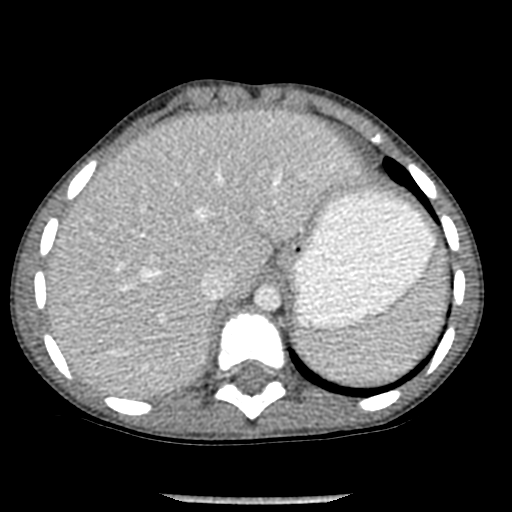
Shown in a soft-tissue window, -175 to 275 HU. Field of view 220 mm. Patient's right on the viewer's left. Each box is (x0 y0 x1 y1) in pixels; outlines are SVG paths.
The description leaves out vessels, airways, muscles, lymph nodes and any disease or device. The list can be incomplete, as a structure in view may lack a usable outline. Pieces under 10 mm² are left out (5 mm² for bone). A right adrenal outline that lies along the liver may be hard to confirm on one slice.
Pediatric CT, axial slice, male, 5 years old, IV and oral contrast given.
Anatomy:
- Spinal canal: (235 360 268 390)
- Left lung: outline M292 354H294L314 374L329 383L345 388L384 389L366 396L349 395L331 391L304 377L293 362Z; outline M385 158H391L408 172L413 181L426 197L430 206L429 209L409 189L391 178L384 168L383 162Z; about 2.8 cm² on this slice
- Liver: outline M236 109L296 111L323 119L361 156L366 166L365 176L333 186L303 226L279 245L260 268L245 275L219 301L211 323L205 367L195 381L161 402L131 399L95 389L74 371L65 358L48 312L50 258L64 216L98 172L148 129L181 116Z; about 103.1 cm² on this slice
- Spleen: outline M440 245L446 253L448 265L445 311L430 347L409 369L387 383L358 386L333 381L303 359L292 341V328L336 332L380 318L424 278Z; about 17.3 cm² on this slice
- Stomach: outline M350 184H383L407 195L433 224L438 235L437 248L418 281L377 317L347 328L318 330L299 327L292 320L287 273L280 266V254L304 232L323 201L338 188Z; about 30.9 cm² on this slice
- Skeleton: (34 272 46 308); (40 218 58 254); (44 335 70 377); (67 161 95 198); (106 397 149 415); outline M272 382H278L283 388L284 393L268 404L254 418L248 417L237 406L228 401L219 399L216 396L220 388L226 385H233L242 394L252 397L261 394L265 387Z; outline M240 313L262 315L275 327L282 346L283 364L281 366L274 367L257 359L248 358L227 369L220 367L218 356L221 352L222 330L230 318Z; (361 391 398 410); (409 164 436 198); (428 328 454 373); (441 215 459 250); (453 270 465 304)
- Outer skin contour: outline M201 79L298 83L339 94L390 127L431 169L459 206L473 235L482 270L480 322L468 350L456 367L426 398L403 415L373 427L301 437L243 441L159 437L103 421L74 406L40 376L25 356L12 324L10 282L20 240L37 207L61 176L132 110L172 87Z